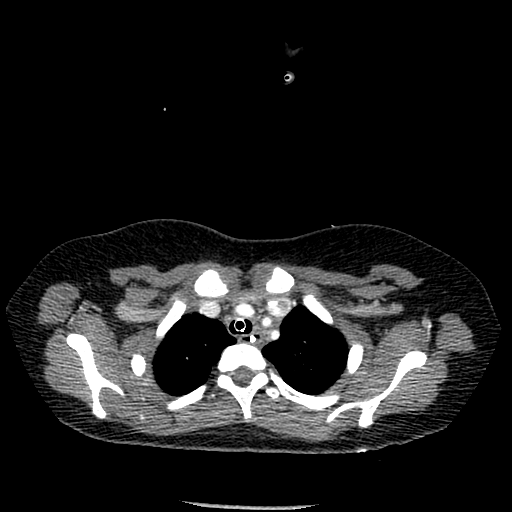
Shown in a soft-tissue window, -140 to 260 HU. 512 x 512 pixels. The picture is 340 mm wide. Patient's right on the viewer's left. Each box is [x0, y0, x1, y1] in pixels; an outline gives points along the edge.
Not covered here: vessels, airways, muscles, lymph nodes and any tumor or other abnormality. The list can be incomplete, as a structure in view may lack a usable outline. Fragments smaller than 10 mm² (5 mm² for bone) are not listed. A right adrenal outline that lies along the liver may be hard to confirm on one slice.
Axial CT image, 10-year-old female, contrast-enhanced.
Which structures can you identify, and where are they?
Right lung: outline 188,314 199,314 219,321 229,335 229,343 222,349 203,383 186,393 172,395 156,380 154,358 169,330
Spinal canal: outline 240,367 247,367 252,371 252,376 249,380 245,382 238,382 233,379 232,373 234,370
Esophagus: [239, 332, 261, 343]
Left lung: outline 298,306 302,306 335,330 345,343 347,354 343,369 330,385 318,393 305,393 287,383 262,352 265,346 280,337 283,320
Bones: outline 70,334 79,334 85,337 91,347 94,363 98,373 103,378 115,384 122,391 122,393 119,393 106,386 100,389 98,393 98,400 105,412 104,417 99,417 93,412 93,401 91,396 92,391 89,388 83,370 81,369 83,366 80,357 66,341 66,338; outline 135,354 140,355 145,362 145,367 140,375 136,375 132,370 131,366 131,361; outline 176,300 182,302 185,305 185,309 178,319 162,335 157,335 156,330 158,326 168,314; outline 201,386 203,386 203,392 198,400 177,409 172,409 170,407 170,404 172,402 178,398 189,394; outline 210,269 217,273 221,283 224,286 224,289 223,292 219,295 203,296 195,290 194,284 196,280 205,271; outline 260,372 265,374 268,379 264,385 255,391 251,398 249,407 251,416 246,418 238,401 228,390 220,387 218,385 217,380 219,376 223,374 228,376 236,386 240,388 246,388 250,384 252,379; outline 237,344 246,344 256,348 265,362 264,368 260,370 253,370 246,365 240,365 231,371 221,371 218,365 222,357 222,354 228,347; outline 271,374 274,374 291,388 302,394 306,394 309,396 334,395 336,396 336,399 332,404 321,409 315,410 306,407 300,403 292,401 286,398 281,393 274,398 266,392 268,388 278,388 271,378; outline 277,267 284,270 293,278 292,286 285,292 270,291 267,288 267,283 271,279 274,269; outline 308,295 311,295 329,313 332,318 331,322 324,321 308,308 304,303 304,298; outline 412,351 422,352 425,354 425,362 422,366 409,370 399,381 397,386 379,402 372,414 370,424 364,427 359,424 358,421 362,413 362,408 357,405 341,411 331,421 326,420 335,409 344,404 367,401 381,394 389,387 401,359 407,353; outline 354,345 358,345 361,347 362,355 361,361 357,369 352,373 348,367 348,355 350,349
Skin surface: outline 163,218 186,220 248,239 291,237 344,224 373,224 399,230 453,257 477,277 497,317 495,344 475,386 450,421 438,431 400,445 359,453 304,454 168,449 92,439 65,424 39,391 12,333 8,304 38,262 60,244 128,224